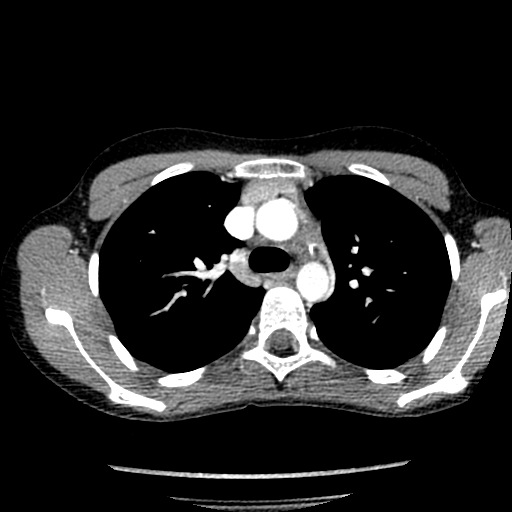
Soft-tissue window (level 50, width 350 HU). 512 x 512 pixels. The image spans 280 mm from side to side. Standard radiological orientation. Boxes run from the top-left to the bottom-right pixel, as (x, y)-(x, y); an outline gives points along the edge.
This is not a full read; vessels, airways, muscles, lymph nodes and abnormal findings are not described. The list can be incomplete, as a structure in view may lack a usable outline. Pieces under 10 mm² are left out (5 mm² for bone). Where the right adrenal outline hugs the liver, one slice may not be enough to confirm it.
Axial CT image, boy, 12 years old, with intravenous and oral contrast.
Outlined structures:
- Right lung: outline (192, 172) (206, 172) (223, 183) (237, 186) (237, 200) (223, 218) (222, 225) (239, 244) (229, 252) (223, 252) (210, 266) (196, 255) (191, 261) (193, 269) (171, 271) (160, 276) (191, 276) (205, 282) (205, 296) (228, 272) (241, 284) (260, 288) (263, 294) (246, 331) (230, 349) (193, 369) (169, 371) (135, 356) (122, 342) (100, 293) (100, 253) (115, 223) (144, 193) (169, 178) with a hole (183, 283) (188, 284) (188, 294) (178, 298) (167, 311) (153, 315)
- Thymus: outline (281, 178) (291, 180) (293, 183) (293, 187) (290, 189) (283, 189) (273, 193) (269, 193) (253, 203) (244, 203) (242, 201) (243, 192) (247, 185) (251, 182)
- Spinal canal: (269, 329)-(292, 349)
- Esophagus: (277, 265)-(297, 280)
- Left lung: outline (338, 176) (372, 180) (409, 201) (435, 227) (447, 253) (449, 287) (437, 326) (420, 350) (391, 367) (369, 367) (339, 355) (322, 340) (311, 315) (316, 305) (326, 302) (334, 293) (336, 268) (322, 232) (324, 219) (311, 208) (306, 195) (320, 182) with a hole (354, 232) (360, 237) (360, 250) (352, 255) (349, 247) (355, 243) with a hole (363, 264) (375, 269) (368, 278) (359, 270) with a hole (352, 277) (360, 282) (357, 290) (347, 285) with a hole (366, 295) (374, 301) (365, 308) (363, 299)
- Bones: outline (49, 307) (52, 309) (63, 310) (69, 314) (72, 319) (72, 325) (75, 334) (84, 351) (113, 382) (131, 392) (160, 401) (165, 407) (159, 411) (146, 406) (114, 401) (109, 396) (111, 393) (109, 384) (81, 353) (68, 329) (61, 324) (52, 324) (48, 321) (45, 316) (45, 311); (88, 254)-(97, 295); outline (110, 336) (114, 336) (125, 348) (130, 355) (136, 369) (130, 369) (117, 356) (110, 343); (152, 163)-(191, 184); outline (200, 368) (203, 369) (200, 376) (194, 382) (188, 385) (166, 386) (162, 385) (159, 382) (161, 378) (168, 375) (190, 372); (236, 159)-(305, 179); outline (276, 287) (286, 287) (297, 293) (303, 306) (307, 324) (304, 333) (306, 341) (312, 349) (321, 352) (330, 360) (329, 363) (318, 359) (307, 361) (288, 371) (280, 380) (260, 362) (243, 356) (258, 345) (260, 315) (264, 299) (267, 293) with a hole (280, 327) (290, 330) (300, 343) (299, 352) (296, 355) (279, 358) (263, 350) (265, 339) (273, 330); outline (353, 164) (368, 166) (378, 171) (384, 176) (388, 183) (386, 184) (366, 175) (352, 171) (350, 167); (367, 370)-(404, 384); outline (499, 289) (504, 289) (506, 291) (506, 296) (499, 303) (493, 305) (489, 310) (481, 334) (461, 367) (460, 375) (466, 384) (461, 389) (454, 392) (436, 391) (426, 393) (406, 402) (401, 406) (397, 401) (402, 395) (435, 383) (447, 375) (456, 366) (465, 354) (476, 334) (481, 317) (480, 302) (482, 296) (486, 293) (494, 292); outline (441, 328) (445, 329) (445, 333) (439, 349) (429, 361) (425, 362) (423, 360) (424, 353) (437, 332); outline (447, 235) (449, 235) (454, 241) (458, 253) (459, 273) (456, 279) (454, 279) (452, 274) (450, 258) (446, 246) (445, 238)
- Skin surface: outline (355, 125) (394, 128) (427, 141) (445, 155) (476, 197) (510, 216) (510, 301) (489, 360) (471, 393) (459, 406) (438, 415) (402, 419) (319, 407) (284, 406) (248, 407) (168, 423) (133, 421) (102, 413) (76, 400) (46, 378) (24, 355) (16, 342) (1, 298) (1, 257) (21, 228) (36, 214) (61, 199) (104, 149) (127, 136) (164, 127) (276, 138)